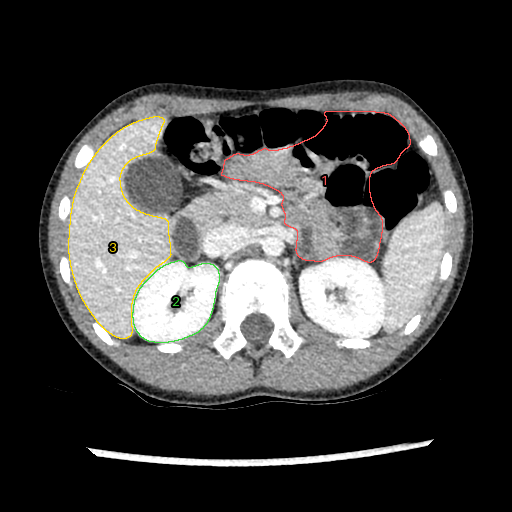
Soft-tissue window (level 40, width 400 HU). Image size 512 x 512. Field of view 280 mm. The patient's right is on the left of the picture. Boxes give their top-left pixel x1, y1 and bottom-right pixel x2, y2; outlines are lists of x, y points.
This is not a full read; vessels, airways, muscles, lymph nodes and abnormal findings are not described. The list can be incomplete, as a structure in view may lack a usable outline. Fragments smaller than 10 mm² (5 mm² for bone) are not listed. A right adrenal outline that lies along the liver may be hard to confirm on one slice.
Transverse CT slice, boy, 9 years old, with intravenous contrast.
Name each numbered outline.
1: small intestine
2: right kidney
3: liver
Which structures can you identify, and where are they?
| Structure | Location |
|---|---|
| Liver | outline [153, 116, 164, 119, 155, 149, 131, 159, 122, 169, 119, 179, 124, 197, 134, 208, 168, 221, 171, 254, 136, 289, 131, 304, 131, 335, 119, 338, 96, 321, 76, 287, 68, 253, 70, 213, 82, 174, 98, 149, 123, 127]; 40.0 cm² |
| Gallbladder | outline [150, 155, 166, 159, 179, 174, 182, 190, 181, 201, 178, 207, 170, 213, 152, 214, 145, 212, 136, 207, 124, 191, 122, 176, 128, 164, 137, 158]; 8.6 cm² |
| Right kidney | outline [177, 260, 183, 261, 188, 267, 210, 263, 218, 269, 219, 282, 210, 317, 198, 332, 182, 339, 148, 341, 139, 335, 133, 324, 134, 299, 142, 284, 157, 269]; 16.6 cm² |
| Large intestine | outline [268, 106, 295, 110, 311, 108, 320, 112, 325, 120, 314, 134, 290, 145, 273, 149, 261, 147, 251, 153, 233, 152, 222, 161, 220, 171, 211, 176, 185, 169, 163, 143, 162, 132, 170, 116, 238, 116]; outline [409, 148, 413, 148, 425, 156, 432, 170, 431, 181, 422, 196, 420, 207, 407, 213, 384, 242, 384, 218, 372, 197, 372, 176, 381, 168, 395, 165]; 30.1 cm² |
| Duodenum | x1=170 y1=206 x2=203 y2=262; 4.1 cm² |
| Pancreas | x1=188 y1=190 x2=266 y2=226; 6.0 cm² |
| Small intestine | outline [325, 111, 388, 113, 409, 134, 410, 144, 397, 160, 376, 168, 369, 177, 371, 200, 382, 219, 378, 252, 371, 262, 350, 255, 337, 255, 322, 261, 302, 259, 295, 250, 297, 231, 284, 223, 281, 193, 262, 183, 221, 175, 224, 160, 233, 154, 248, 155, 263, 148, 277, 150, 314, 136, 327, 120]; 46.5 cm² |
| Spinal canal | x1=240 y1=312 x2=274 y2=344 |
| Left kidney | outline [340, 257, 364, 262, 375, 272, 381, 283, 384, 297, 383, 321, 380, 328, 369, 337, 349, 338, 332, 333, 311, 320, 302, 305, 299, 289, 301, 272, 310, 266]; 16.8 cm² |
| Spleen | outline [435, 202, 442, 207, 445, 224, 439, 269, 427, 295, 408, 322, 396, 331, 384, 332, 382, 327, 386, 300, 381, 272, 384, 250, 392, 233, 408, 214]; 17.0 cm² |
| Bones | x1=58 y1=197 x2=70 y2=219; x1=59 y1=257 x2=70 y2=282; x1=75 y1=145 x2=93 y2=167; x1=93 y1=323 x2=114 y2=345; x1=158 y1=343 x2=181 y2=353; outline [248, 260, 269, 262, 283, 275, 288, 285, 288, 321, 302, 339, 288, 358, 281, 350, 270, 345, 274, 323, 267, 314, 257, 309, 248, 313, 239, 325, 246, 341, 244, 346, 227, 359, 213, 343, 226, 324, 224, 302, 229, 275, 235, 267]; x1=337 y1=338 x2=369 y2=348; x1=403 y1=314 x2=420 y2=334; x1=419 y1=135 x2=437 y2=155; x1=440 y1=253 x2=452 y2=279; x1=444 y1=190 x2=456 y2=212 |
| Skin surface | outline [340, 79, 379, 82, 404, 93, 441, 130, 461, 167, 471, 203, 471, 252, 457, 298, 438, 330, 411, 360, 382, 383, 326, 403, 296, 403, 256, 397, 208, 407, 187, 407, 153, 399, 124, 385, 89, 355, 70, 333, 52, 300, 42, 268, 39, 245, 41, 210, 52, 174, 66, 148, 106, 105, 141, 86, 179, 83, 265, 90] |